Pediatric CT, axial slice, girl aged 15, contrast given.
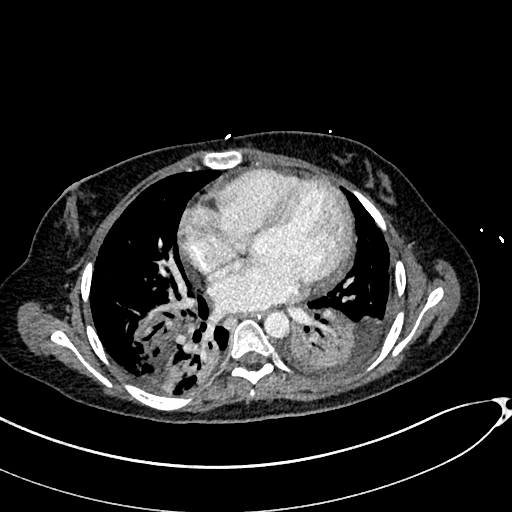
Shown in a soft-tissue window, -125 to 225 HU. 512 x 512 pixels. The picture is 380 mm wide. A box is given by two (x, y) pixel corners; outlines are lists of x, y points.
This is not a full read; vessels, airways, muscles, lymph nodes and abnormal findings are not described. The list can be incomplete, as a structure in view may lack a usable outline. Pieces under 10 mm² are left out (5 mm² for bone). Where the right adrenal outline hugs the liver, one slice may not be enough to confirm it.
On this slice:
Spinal canal: outline (248, 351) (256, 351) (259, 354) (261, 358) (261, 364) (258, 368) (248, 369) (243, 366) (242, 358) (243, 355)
Right lung: outline (204, 170) (215, 170) (218, 175) (192, 195) (179, 219) (175, 242) (182, 270) (171, 251) (166, 258) (156, 259) (157, 272) (167, 281) (166, 299) (146, 311) (132, 311) (137, 317) (137, 325) (131, 346) (138, 350) (140, 359) (135, 365) (135, 372) (129, 371) (111, 356) (92, 317) (90, 289) (98, 252) (114, 223) (145, 189) (174, 174) with a hole (159, 238) (163, 243) (160, 252) (157, 247); (142, 364)-(150, 371); (198, 298)-(207, 317); outline (218, 327) (221, 327) (227, 331) (227, 343) (223, 348) (219, 345) (214, 337) (214, 332)
Left lung: outline (348, 194) (353, 195) (373, 219) (387, 246) (389, 256) (386, 270) (387, 299) (381, 317) (367, 313) (356, 320) (331, 305) (319, 307) (313, 305) (317, 300) (327, 297) (338, 286) (342, 290) (346, 289) (355, 278) (349, 272) (356, 259) (358, 235) (356, 218) (348, 200) with a hole (350, 293) (354, 293) (356, 298) (352, 302) (343, 304) (340, 297)
Heart: outline (247, 165) (311, 172) (327, 179) (343, 192) (353, 216) (355, 250) (348, 272) (325, 293) (270, 309) (228, 311) (213, 305) (192, 285) (177, 246) (177, 232) (183, 213) (192, 197) (202, 188) (226, 172)
Esophagus: outline (259, 311) (264, 311) (266, 313) (261, 322) (258, 322) (251, 318) (244, 318) (239, 320) (236, 316) (239, 313)
Right breast: outline (76, 183) (82, 183) (87, 186) (94, 192) (97, 198) (89, 204) (82, 203) (78, 206) (80, 236) (78, 239) (71, 241) (66, 239) (62, 235) (57, 227) (56, 220) (64, 209) (69, 189)
Left breast: outline (337, 151) (362, 153) (376, 161) (388, 173) (393, 182) (398, 199) (398, 206) (390, 207) (371, 193) (333, 156) (333, 153)
Bones: outline (55, 331) (63, 332) (84, 361) (104, 377) (111, 384) (111, 386) (107, 386) (97, 378) (83, 364) (77, 355) (70, 348) (67, 346) (60, 345) (53, 341) (51, 339) (51, 335); outline (88, 264) (91, 264) (92, 271) (89, 284) (89, 291) (87, 298) (85, 300) (82, 297) (81, 293) (81, 279) (84, 270); outline (88, 326) (95, 332) (101, 344) (107, 363) (104, 362) (94, 351) (87, 335); outline (126, 386) (133, 386) (155, 396) (188, 399) (189, 401) (181, 407) (175, 409) (158, 409) (134, 397) (128, 391); outline (224, 152) (237, 152) (240, 156) (239, 161) (234, 166) (227, 168) (213, 168) (206, 164) (206, 156) (208, 154); outline (246, 320) (251, 320) (260, 328) (267, 342) (273, 348) (272, 352) (269, 352) (266, 355) (264, 355) (254, 349) (249, 349) (239, 357) (234, 357) (232, 355) (231, 352) (234, 343) (233, 337) (235, 329); outline (267, 363) (272, 365) (273, 369) (269, 373) (259, 378) (255, 383) (252, 383) (248, 379) (240, 375) (232, 375) (232, 371) (235, 368) (243, 368) (247, 371) (256, 372); (276, 360)-(288, 370); outline (355, 192) (363, 196) (379, 212) (385, 224) (384, 229) (378, 224) (366, 209) (355, 194); outline (401, 312) (403, 314) (401, 329) (392, 347) (379, 362) (369, 369) (370, 366) (379, 357) (387, 335) (397, 315); outline (437, 288) (442, 289) (443, 295) (438, 302) (429, 307) (423, 313) (410, 339) (401, 350) (394, 355) (392, 353) (394, 348) (405, 339) (412, 331) (419, 315) (428, 300) (429, 295); outline (398, 262) (402, 264) (405, 273) (405, 286) (401, 294) (398, 293) (395, 277) (396, 264)
Skin surface: outline (280, 130) (334, 134) (367, 146) (407, 178) (464, 247) (477, 273) (479, 303) (469, 331) (446, 359) (402, 385) (346, 407) (244, 423) (165, 423) (106, 411) (76, 401) (1, 360) (0, 283) (25, 259) (42, 218) (68, 187) (119, 162) (153, 150)